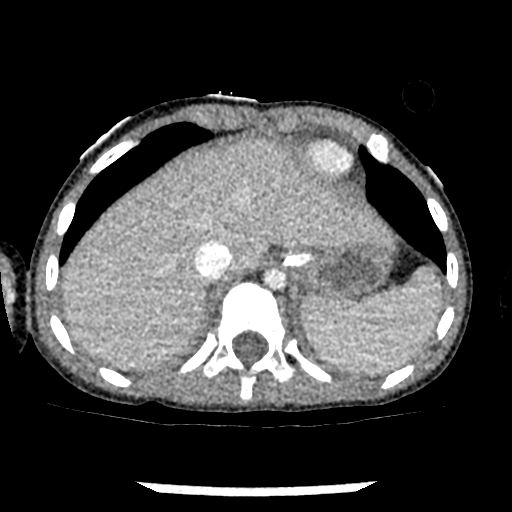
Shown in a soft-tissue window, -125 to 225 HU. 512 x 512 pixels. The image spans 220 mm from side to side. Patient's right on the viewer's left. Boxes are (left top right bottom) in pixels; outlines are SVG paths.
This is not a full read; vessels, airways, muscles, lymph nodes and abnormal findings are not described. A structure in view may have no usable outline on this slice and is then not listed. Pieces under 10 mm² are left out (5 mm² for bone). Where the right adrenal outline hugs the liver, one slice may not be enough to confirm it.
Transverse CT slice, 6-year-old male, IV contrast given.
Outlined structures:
Spinal canal: outline M247 330L259 333L264 337L267 342V348L265 353L258 360L250 363L241 361L236 356L232 345L236 335Z
Right lung: outline M180 122L194 124L209 136L181 149L117 196L92 221L62 260L60 253L64 237L72 223L78 202L90 183L124 154L139 146L149 134Z; about 8.9 cm² on this slice
Left lung: outline M361 148L381 168L388 166L403 175L422 196L429 215L441 235L445 249L443 268L429 255L416 248L369 199L366 168L360 156Z; about 7.4 cm² on this slice
Heart: outline M306 132L330 134L344 141L354 151L364 176V188L357 199L345 201L331 195L312 182L293 162L287 152L286 144L291 137Z; about 6.8 cm² on this slice
Liver: outline M250 139L272 143L323 193L376 217L390 232L394 250L380 243L362 240L325 246L271 244L259 261L234 269L230 251L224 245L205 242L194 254L195 267L206 283L203 313L195 333L177 354L151 367L128 369L106 363L86 351L70 330L63 295L66 269L82 239L114 205L164 168L192 154Z; about 66.9 cm² on this slice
Spleen: outline M424 265L429 266L439 278V310L425 341L406 359L382 371H359L335 365L312 348L300 317V301L304 296L359 301L370 294L402 285Z; about 17.8 cm² on this slice
Stomach: outline M352 242L380 246L391 258V270L383 283L355 296L317 291L297 272L276 265L271 257L276 249H321Z; about 8.5 cm² on this slice
Skeleton: (45 255 58 290); (50 316 73 352); (57 203 74 234); (90 142 132 172); (100 368 130 386); outline M209 333L213 335L217 343L198 366L189 371L182 372L181 369L183 365L199 350L207 339Z; outline M242 283L255 284L267 290L276 301L284 330L281 352L285 362L292 369L291 375L283 381L267 368L259 371L252 369L269 349L266 338L252 329L241 331L231 341L233 353L241 363V368L226 365L211 376L204 372V367L219 345L218 328L222 319L224 299L232 288Z; (240 377 255 399); outline M293 339L296 341V347L298 352L308 361L324 371L330 377L329 381H322L310 375L302 367L299 360L294 355L285 351V348L288 343Z; (367 134 387 161); (382 365 413 388); (428 199 447 230); (437 307 454 339); (447 253 458 287)
Outer skin contour: outline M207 94L239 98L252 104L269 100H310L346 108L382 126L433 173L453 209L465 241L473 277V294L457 350L432 381L410 395L382 405L300 413H201L157 404L125 405L100 399L75 387L14 332L1 308L4 304L0 282L1 243L17 248L31 244L56 196L81 158L130 117L159 104Z